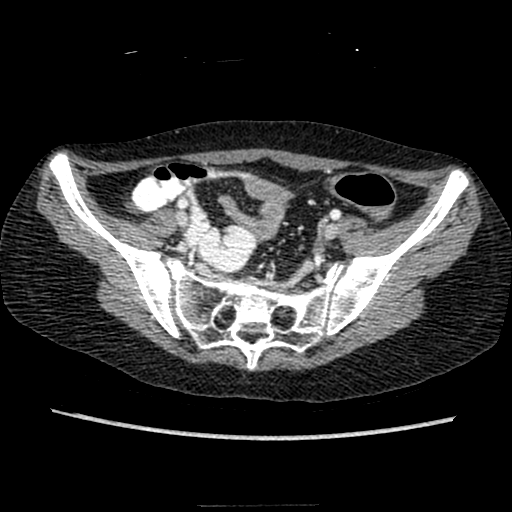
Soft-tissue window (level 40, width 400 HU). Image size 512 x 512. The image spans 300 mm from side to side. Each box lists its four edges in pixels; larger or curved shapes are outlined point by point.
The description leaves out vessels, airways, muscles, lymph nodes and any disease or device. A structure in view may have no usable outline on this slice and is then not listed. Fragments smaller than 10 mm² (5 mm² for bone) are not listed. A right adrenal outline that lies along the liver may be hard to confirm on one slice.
Axial CT, 12 y, girl, IV and oral contrast given.
Outlined structures:
Small intestine: outline (169, 161) (240, 170) (290, 188) (292, 194) (286, 204) (283, 223) (272, 237) (256, 246) (238, 270) (225, 272) (209, 266) (184, 242) (190, 213) (186, 196) (177, 197) (150, 212) (139, 211) (132, 205) (131, 195) (139, 180) (156, 165)
Large intestine: outline (323, 215) (327, 216) (327, 221) (322, 229) (322, 236) (326, 246) (326, 255) (321, 261) (317, 263) (313, 255) (313, 246) (316, 237) (317, 225) (320, 218); outline (368, 171) (377, 172) (386, 177) (396, 193) (396, 200) (392, 209) (379, 221) (373, 221) (358, 207) (339, 198) (327, 187) (327, 181) (332, 176)
Bones: outline (59, 154) (66, 156) (76, 188) (85, 206) (101, 226) (123, 244) (159, 254) (159, 260) (167, 270) (170, 280) (171, 287) (167, 302) (177, 329) (176, 337) (154, 317) (141, 297) (138, 283) (125, 258) (105, 238) (89, 229) (66, 200) (60, 183) (50, 167) (52, 160); outline (455, 170) (465, 176) (467, 184) (447, 213) (392, 264) (387, 278) (382, 280) (366, 306) (335, 333) (328, 334) (326, 326) (321, 334) (295, 331) (292, 327) (298, 311) (289, 304) (278, 305) (269, 315) (269, 326) (273, 330) (270, 341) (288, 345) (271, 345) (263, 349) (250, 368) (247, 356) (235, 345) (200, 346) (233, 340) (229, 328) (236, 319) (234, 304) (241, 303) (241, 295) (185, 276) (179, 281) (182, 286) (178, 289) (181, 297) (185, 298) (179, 307) (192, 325) (200, 327) (188, 329) (177, 314) (176, 281) (166, 264) (169, 259) (179, 261) (187, 271) (207, 282) (246, 284) (290, 297) (325, 287) (329, 270) (334, 265) (341, 266) (335, 286) (355, 258) (386, 255) (400, 246) (429, 215) with a hole (248, 321) (265, 322) (269, 336) (255, 344) (240, 339) (236, 335) (239, 324); left=212, top=301, right=225, bottom=316; left=291, top=346, right=305, bottom=351
Skin surface: outline (220, 120) (321, 122) (398, 144) (440, 152) (464, 162) (479, 177) (510, 223) (510, 299) (493, 344) (456, 369) (396, 391) (331, 403) (282, 403) (256, 398) (200, 397) (148, 385) (43, 337) (23, 325) (10, 312) (1, 299) (1, 219) (46, 154) (65, 144) (118, 143)